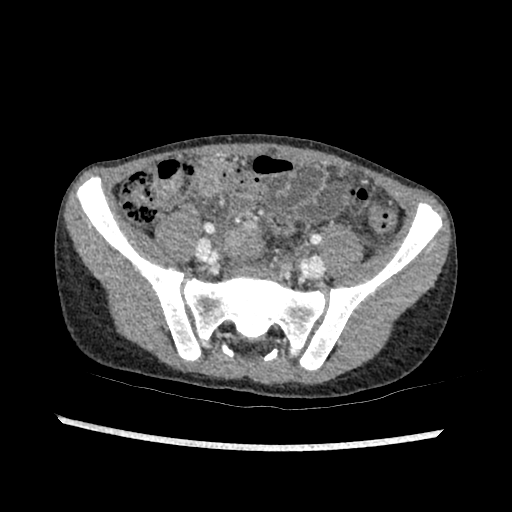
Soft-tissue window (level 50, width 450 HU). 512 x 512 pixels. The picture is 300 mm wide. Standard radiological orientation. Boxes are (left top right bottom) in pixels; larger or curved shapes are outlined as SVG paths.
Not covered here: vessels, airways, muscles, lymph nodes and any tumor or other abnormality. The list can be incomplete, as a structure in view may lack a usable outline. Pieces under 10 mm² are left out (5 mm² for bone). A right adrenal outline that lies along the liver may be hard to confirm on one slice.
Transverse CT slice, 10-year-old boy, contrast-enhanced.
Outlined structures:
- Small intestine: outline M257 154L324 168L332 182L342 181L348 185L347 203L328 218L300 221L286 210L268 207L257 198L251 204L250 213L262 226L265 235L244 231L237 241L239 257L234 259L226 250V236L243 219L231 214L222 199L200 195L191 189L204 158L234 162L248 169Z; about 27.0 cm² on this slice
- Large intestine: outline M169 158H182L196 165L195 176L189 191L182 199L166 204L151 226L141 228L132 224L123 214L119 203V191L122 183L137 170Z; (239 232 265 258); (267 212 295 235); outline M352 186H361L367 189L377 203L387 206L395 213L396 226L391 233L381 239L376 236L368 220V209L366 207H358L348 197L347 190Z; about 20.1 cm² on this slice
- Skeleton: outline M92 177L100 179L108 207L120 231L134 250L149 262L165 269L171 268L184 275L180 293L187 319L200 350L196 359L186 360L178 353L152 285L128 258L105 239L83 210L77 191Z; outline M237 277L270 280L293 291H318L323 294V311L295 353L291 352L286 333L275 322L261 335L248 337L238 331L232 320L225 319L206 340L199 336L196 320L183 293L186 281L194 278L205 283H218Z; (222 345 233 356); (264 349 277 361); outline M420 203L429 205L439 215L442 222L440 228L413 259L382 282L353 309L322 364L313 370L303 367L300 359L323 321L329 305L330 290L356 286L376 276L400 248Z
- Outer skin contour: outline M223 134H270L328 144L418 183L443 202L455 232V294L437 343L413 371L389 385L346 397L277 399L208 389L112 369L94 361L76 345L62 316L54 266L58 211L72 181L82 170L97 162L124 158L184 140Z